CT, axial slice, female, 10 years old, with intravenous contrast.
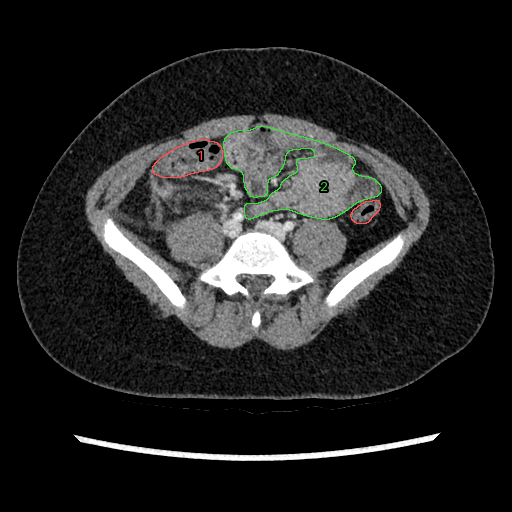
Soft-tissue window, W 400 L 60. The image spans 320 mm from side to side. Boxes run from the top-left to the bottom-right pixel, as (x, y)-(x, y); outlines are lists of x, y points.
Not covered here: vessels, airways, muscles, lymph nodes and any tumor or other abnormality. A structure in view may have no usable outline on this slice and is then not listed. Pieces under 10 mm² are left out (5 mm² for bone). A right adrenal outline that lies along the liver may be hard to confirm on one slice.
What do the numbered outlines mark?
1: large intestine
2: small intestine
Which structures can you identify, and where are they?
Small intestine at outline (256, 126) (317, 140) (349, 154) (355, 160) (353, 171) (374, 178) (380, 184) (381, 192) (329, 219) (288, 209) (246, 218) (246, 203) (265, 200) (297, 170) (296, 159) (314, 155) (310, 148) (290, 150) (278, 174) (268, 180) (267, 193) (250, 196) (244, 187) (242, 173) (226, 163) (223, 141) (230, 132). Large intestine: outline (198, 139) (214, 141) (221, 146) (222, 158) (216, 167) (180, 177) (162, 177) (152, 172) (152, 166) (160, 157) (178, 146); outline (372, 200) (379, 200) (379, 210) (366, 223) (354, 222) (350, 216) (352, 210) (361, 203). The skeleton is at outline (109, 219) (125, 238) (166, 273) (177, 286) (185, 300) (182, 307) (173, 304) (157, 284) (138, 265) (109, 246) (104, 238) (104, 225); outline (254, 232) (274, 237) (292, 262) (306, 272) (312, 281) (285, 294) (264, 293) (275, 280) (273, 275) (239, 273) (235, 279) (247, 290) (247, 294) (240, 291) (228, 294) (219, 286) (201, 279) (202, 274) (223, 258) (238, 237); (252, 312)-(260, 326); outline (398, 236) (402, 239) (403, 243) (397, 255) (389, 263) (364, 278) (334, 305) (331, 306) (328, 304) (326, 300) (327, 297) (342, 278) (376, 254). The outer skin contour is at outline (267, 47) (309, 50) (357, 68) (406, 102) (444, 142) (473, 186) (489, 229) (494, 279) (490, 304) (480, 328) (462, 349) (418, 380) (391, 393) (364, 399) (154, 398) (119, 393) (84, 381) (57, 363) (40, 345) (26, 321) (18, 295) (18, 248) (42, 185) (86, 126) (114, 99) (148, 74) (202, 52).